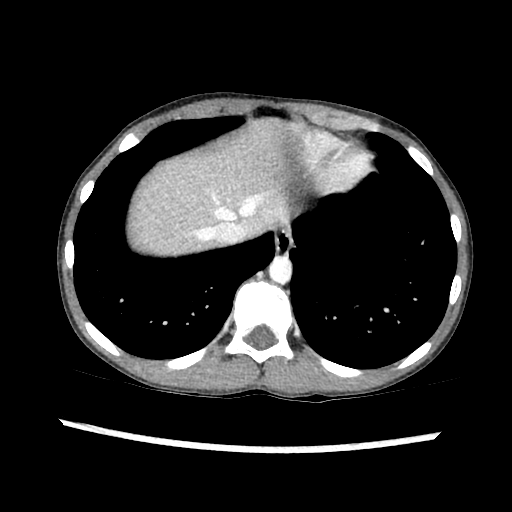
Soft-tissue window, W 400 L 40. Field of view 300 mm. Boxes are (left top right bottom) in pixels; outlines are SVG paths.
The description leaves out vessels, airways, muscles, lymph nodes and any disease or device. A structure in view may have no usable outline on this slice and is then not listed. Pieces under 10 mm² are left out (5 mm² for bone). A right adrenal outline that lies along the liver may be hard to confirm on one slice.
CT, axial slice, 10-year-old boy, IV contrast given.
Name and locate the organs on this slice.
[{"structure": "right lung", "location": ["outline M229 116L241 122L158 159L139 176L123 213V241L128 251L139 258L177 260L231 248L270 234L273 256L264 267L237 286L225 320L202 347L176 357L157 359L135 355L107 337L88 318L80 304L74 284V231L80 209L110 163L157 128L177 120Z"]},
{"structure": "liver", "location": ["outline M266 117L285 122L284 144L299 183L300 210L292 219L273 223L253 237H247L244 227L234 221L197 227L192 231L200 240H219L224 245L188 253L153 254L131 245L127 222L132 199L140 183L154 168L165 161L216 147L251 121Z"]},
{"structure": "vertebral canal", "location": ["(249 326 274 349)"]},
{"structure": "esophagus", "location": ["(275 228 292 254)"]},
{"structure": "heart", "location": ["outline M290 122L309 124L360 141L371 155L370 169L345 189L328 194L314 192L301 177L290 155L286 142V127Z"]},
{"structure": "left lung", "location": ["outline M375 132L400 144L435 183L449 214V226L455 241V271L443 316L420 345L386 365L351 367L321 355L306 340L292 305L290 283L294 264L290 251L296 247L294 225L297 220L317 212L335 198L348 196L355 200L366 195L380 173L378 152L371 135Z"]},
{"structure": "bone", "location": ["(64 240 73 267)", "(80 181 93 202)", "outline M87 322L91 324L111 342L118 351V355H115L103 348L87 332L85 327V324Z", "(119 133 138 151)", "outline M202 349L205 350L201 358L186 368L173 369L167 365L168 362L174 359L186 356Z", "outline M259 281L278 287L287 297L292 320L285 338L292 353L290 358L276 355L258 362L246 353H230L225 350L236 330L233 314L237 294L245 284Z with a hole M261 323L268 325L279 341L275 345L259 351L245 343L242 336Z", "outline M322 359L341 366L352 368L359 371L360 373L356 376L350 377L339 376L328 371L323 366L321 362Z", "outline M425 343H429L430 348L423 356L405 367H399V365L409 355Z", "(409 147 432 174)", "(450 276 461 303)", "(451 215 461 240)"]},
{"structure": "body surface (skin)", "location": ["outline M212 92L322 100L366 110L407 130L436 161L456 191L467 216L472 248L471 275L465 302L452 334L440 351L417 372L399 383L358 397L289 399L261 391L219 397L185 395L154 389L124 375L94 353L78 336L64 306L58 272L60 229L76 183L131 122L175 100Z"]}]